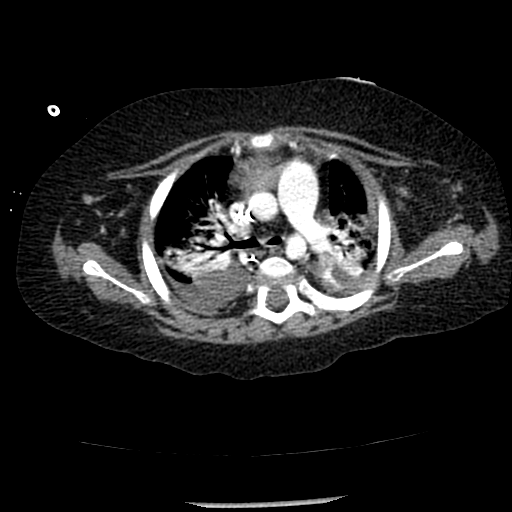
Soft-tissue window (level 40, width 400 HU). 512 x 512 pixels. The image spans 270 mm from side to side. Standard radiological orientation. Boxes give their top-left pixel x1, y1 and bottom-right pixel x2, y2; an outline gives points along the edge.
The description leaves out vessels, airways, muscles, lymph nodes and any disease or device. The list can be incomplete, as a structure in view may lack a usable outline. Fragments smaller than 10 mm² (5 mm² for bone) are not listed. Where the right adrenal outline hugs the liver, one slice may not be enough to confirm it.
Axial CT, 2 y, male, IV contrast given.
On this slice:
- Right lung: outline [220, 150, 231, 157, 234, 165, 235, 193, 232, 200, 214, 207, 210, 218, 211, 234, 208, 237, 200, 239, 188, 249, 178, 250, 171, 258, 161, 257, 154, 248, 153, 227, 170, 189, 193, 162]; x1=166 y1=265 x2=186 y2=281
- Thymus: outline [255, 152, 273, 152, 280, 157, 282, 168, 279, 183, 275, 189, 270, 191, 243, 193, 229, 182, 229, 176, 235, 165, 242, 158]
- Esophagus: x1=247 y1=249 x2=265 y2=266
- Spinal canal: outline [275, 287, 281, 288, 285, 292, 287, 297, 286, 303, 278, 309, 269, 306, 266, 299, 268, 293]
- Left lung: outline [333, 160, 343, 162, 353, 171, 359, 180, 365, 195, 365, 207, 363, 210, 353, 216, 345, 216, 341, 221, 338, 216, 331, 213, 325, 196, 326, 175, 329, 164]
- Bones: outline [88, 260, 93, 260, 99, 265, 105, 273, 121, 284, 141, 292, 148, 299, 148, 301, 142, 301, 133, 292, 125, 289, 101, 275, 86, 273, 83, 269, 83, 266]; outline [144, 243, 149, 248, 155, 260, 157, 268, 167, 290, 167, 300, 162, 298, 149, 280, 143, 261, 142, 249]; outline [172, 174, 175, 175, 171, 183, 171, 186, 159, 209, 152, 217, 150, 214, 150, 204, 152, 198, 159, 185, 168, 176]; x1=252 y1=135 x2=271 y2=146; outline [288, 285, 292, 285, 295, 287, 296, 295, 302, 302, 313, 307, 314, 312, 312, 314, 306, 311, 297, 311, 278, 323, 262, 317, 253, 311, 257, 307, 258, 303, 258, 290, 261, 286, 265, 286, 268, 288, 264, 302, 265, 307, 275, 313, 282, 312, 290, 302, 285, 287]; outline [270, 258, 279, 258, 284, 260, 290, 266, 290, 270, 283, 275, 270, 275, 263, 272, 260, 265, 265, 260]; outline [302, 280, 305, 280, 316, 291, 331, 298, 337, 299, 349, 297, 366, 290, 371, 290, 371, 293, 370, 296, 362, 304, 353, 309, 324, 309, 315, 304, 313, 300, 300, 289, 300, 282]; outline [380, 202, 383, 203, 387, 210, 390, 224, 390, 239, 388, 252, 385, 260, 380, 269, 377, 270, 378, 224]; outline [452, 241, 455, 241, 461, 245, 462, 250, 459, 253, 438, 255, 411, 269, 406, 270, 397, 281, 392, 281, 390, 279, 391, 273, 395, 270, 410, 266, 431, 256, 439, 251, 446, 244]
- Skin surface: outline [334, 77, 366, 80, 416, 102, 466, 134, 489, 156, 510, 212, 510, 297, 497, 310, 463, 327, 398, 339, 350, 353, 317, 371, 237, 379, 189, 373, 106, 349, 54, 328, 25, 302, 18, 287, 16, 258, 26, 200, 51, 163, 102, 119, 132, 102, 172, 90, 267, 86]